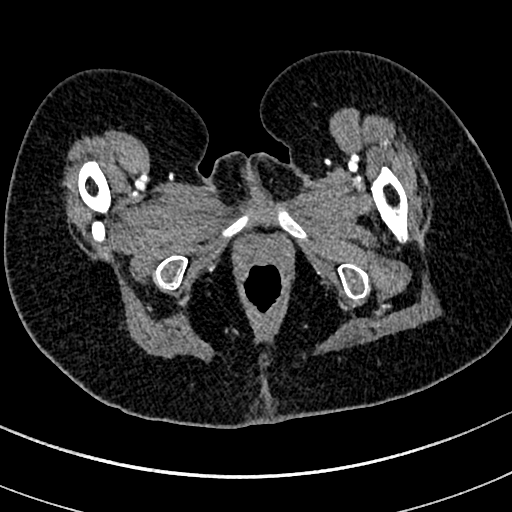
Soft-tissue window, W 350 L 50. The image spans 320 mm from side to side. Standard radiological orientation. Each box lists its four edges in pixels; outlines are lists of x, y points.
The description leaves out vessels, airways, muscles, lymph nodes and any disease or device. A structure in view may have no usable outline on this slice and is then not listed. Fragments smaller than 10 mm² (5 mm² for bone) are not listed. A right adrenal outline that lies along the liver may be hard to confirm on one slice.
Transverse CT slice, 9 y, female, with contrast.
On this slice:
Rectum: left=242, top=262, right=285, bottom=317; 7.4 cm²
Right proximal femur: left=78, top=160, right=110, bottom=212; left=91, top=221, right=104, bottom=242; 5.9 cm²
Left proximal femur: left=371, top=166, right=407, bottom=244; 7.1 cm²
Other bones: left=156, top=255, right=187, bottom=289; left=224, top=216, right=247, bottom=235; outline (281, 212) (285, 212) (301, 228) (305, 233) (304, 237) (298, 237) (293, 235) (281, 225) (279, 220) (279, 215); left=338, top=264, right=368, bottom=298
Skin surface: outline (328, 50) (369, 52) (407, 68) (446, 102) (474, 139) (510, 205) (510, 332) (469, 366) (413, 395) (374, 407) (271, 425) (241, 429) (174, 425) (139, 419) (102, 403) (66, 375) (34, 343) (16, 312) (1, 266) (1, 217) (16, 156) (37, 108) (57, 84) (76, 72) (92, 68) (121, 69) (158, 82) (195, 110) (207, 131) (208, 162) (234, 152) (276, 155) (281, 152) (281, 147) (267, 131) (260, 116) (264, 93) (292, 63)